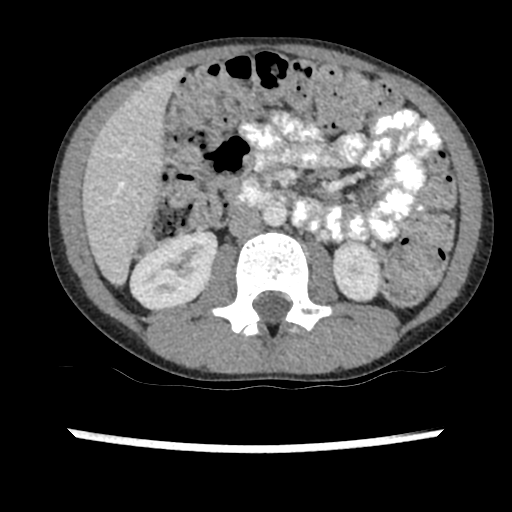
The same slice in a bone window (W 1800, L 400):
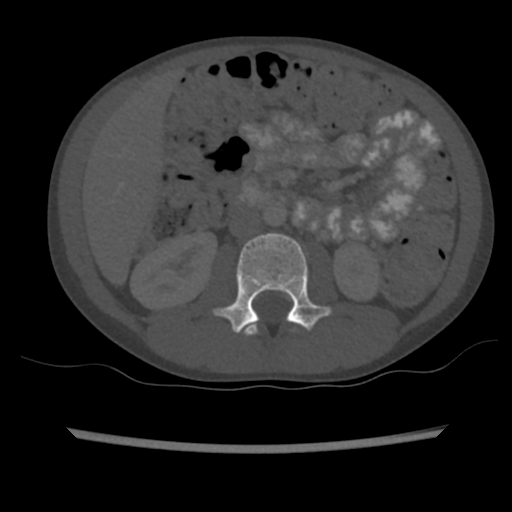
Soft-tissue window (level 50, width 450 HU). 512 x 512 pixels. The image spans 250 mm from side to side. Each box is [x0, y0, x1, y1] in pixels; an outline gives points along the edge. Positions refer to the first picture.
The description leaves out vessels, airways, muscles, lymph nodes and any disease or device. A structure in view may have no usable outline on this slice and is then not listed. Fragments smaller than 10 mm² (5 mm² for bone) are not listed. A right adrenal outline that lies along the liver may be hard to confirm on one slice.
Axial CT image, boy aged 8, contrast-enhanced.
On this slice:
| Structure | Location |
|---|---|
| Liver | outline 175,68 184,70 170,90 165,105 157,191 135,243 126,279 121,284 114,284 101,272 84,224 82,202 88,156 98,134 118,107 141,86 |
| Duodenum | outline 248,176 255,176 259,184 266,190 292,190 296,192 296,195 293,198 290,198 287,195 283,195 260,209 252,206 233,207 234,198 240,189 243,181 |
| Small intestine | outline 405,106 423,114 445,144 434,149 425,160 425,180 413,198 409,213 399,224 399,235 390,243 375,238 366,243 352,238 336,243 326,227 315,234 295,226 288,209 288,200 294,200 300,194 335,204 351,204 360,188 375,184 382,178 383,169 353,165 314,169 285,167 255,172 253,148 238,131 244,120 266,121 267,107 283,107 309,120 326,137 363,133 371,130 381,116 |
| Large intestine | outline 257,50 270,50 290,58 348,68 371,80 383,79 402,96 404,102 398,109 381,114 367,130 333,135 326,134 312,120 284,105 267,105 264,108 265,119 242,119 236,133 249,144 253,161 231,200 231,214 226,224 219,229 205,223 191,232 169,239 134,261 134,252 159,190 166,110 172,90 186,72 200,64; outline 437,150 448,154 456,184 457,213 451,256 432,293 417,305 400,308 382,294 382,270 376,246 379,244 388,249 402,234 401,226 427,181 428,159 |
| Right kidney | outline 199,232 211,232 217,240 209,276 201,292 185,303 160,309 150,309 141,304 130,290 131,275 139,261 173,239 |
| Left kidney | outline 347,241 357,241 365,245 372,252 378,263 380,271 379,290 377,295 370,301 358,302 346,297 335,283 332,271 333,255 335,250 |
| Bones | outline 273,232 288,236 300,245 307,265 307,296 316,305 328,306 331,312 319,318 308,330 286,320 293,305 288,295 268,289 260,292 252,301 259,318 256,322 257,332 246,335 242,329 237,333 227,318 215,315 212,310 225,307 236,299 236,268 245,243 260,234 |
| Skin surface | outline 238,37 324,40 387,62 436,92 460,119 479,152 487,175 493,212 491,250 481,280 466,305 445,327 401,359 375,372 352,379 316,382 214,382 179,377 140,359 101,332 73,303 58,278 49,246 48,199 56,156 75,117 107,83 149,58 187,44 |